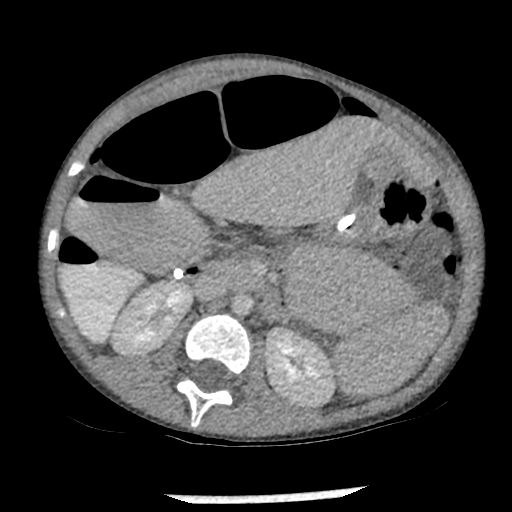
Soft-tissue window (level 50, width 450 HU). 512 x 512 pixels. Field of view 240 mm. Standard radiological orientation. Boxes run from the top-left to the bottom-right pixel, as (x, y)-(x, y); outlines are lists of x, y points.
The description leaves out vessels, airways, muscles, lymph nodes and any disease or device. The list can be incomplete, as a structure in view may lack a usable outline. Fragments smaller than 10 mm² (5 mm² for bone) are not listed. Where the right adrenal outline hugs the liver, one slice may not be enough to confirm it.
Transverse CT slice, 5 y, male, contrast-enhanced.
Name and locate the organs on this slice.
Spinal canal: (193, 360)-(225, 391)
Liver: outline (345, 117) (366, 118) (390, 128) (426, 162) (433, 174) (432, 182) (421, 184) (386, 146) (375, 144) (368, 146) (361, 155) (359, 167) (351, 179) (344, 211) (321, 221) (298, 225) (256, 224) (214, 216) (191, 203) (190, 194) (194, 188) (236, 158) (299, 140)
Gallbladder: (348, 169)-(376, 208)
Stomach: outline (374, 146) (383, 146) (427, 193) (429, 208) (425, 219) (413, 232) (398, 239) (347, 242) (318, 237) (314, 233) (316, 226) (359, 210) (378, 192) (377, 180) (362, 164) (365, 152)
Pancreas: (208, 256)-(261, 291)
Duodenum: (168, 261)-(208, 281); (254, 289)-(281, 313)
Small intestine: outline (436, 179) (451, 202) (461, 241) (462, 277) (457, 306) (452, 314) (443, 306) (416, 299) (399, 271) (370, 248) (373, 242) (408, 238) (423, 225) (431, 207) (429, 187)
Large intestine: outline (257, 74) (322, 80) (339, 94) (341, 109) (332, 120) (315, 131) (258, 150) (234, 148) (224, 162) (201, 179) (164, 188) (164, 193) (185, 202) (204, 218) (211, 231) (212, 247) (206, 255) (176, 265) (162, 275) (143, 272) (146, 280) (117, 312) (107, 338) (101, 343) (90, 341) (70, 313) (57, 269) (57, 250) (64, 234) (64, 213) (82, 180) (100, 169) (88, 164) (89, 156) (119, 125) (148, 108) (200, 88) (212, 88); outline (286, 239) (341, 244) (365, 250) (390, 264) (417, 302) (447, 311) (450, 319) (447, 333) (407, 381) (389, 393) (375, 397) (354, 396) (340, 389) (332, 357) (342, 337) (300, 320) (287, 307) (284, 273) (272, 254) (274, 244)
Right kidney: outline (163, 280) (183, 282) (191, 288) (192, 300) (187, 311) (168, 337) (155, 349) (139, 355) (127, 355) (116, 351) (112, 347) (111, 336) (121, 311) (138, 292)
Left kidney: outline (273, 327) (286, 328) (300, 334) (322, 350) (335, 379) (334, 392) (327, 402) (318, 406) (303, 405) (284, 397) (272, 387) (267, 374) (265, 348) (267, 333)
Bones: (48, 230)-(57, 250); (69, 162)-(83, 175); outline (186, 380) (193, 382) (204, 393) (212, 393) (225, 390) (230, 395) (232, 401) (229, 404) (212, 404) (201, 415) (198, 424) (193, 426) (192, 409) (190, 401) (188, 397) (177, 388) (177, 385) (181, 381); outline (216, 315) (229, 316) (236, 320) (245, 330) (249, 342) (249, 358) (245, 367) (238, 373) (232, 371) (219, 359) (213, 357) (192, 359) (186, 351) (186, 340) (190, 330) (200, 320)
Skin surface: outline (229, 53) (262, 54) (290, 60) (400, 103) (445, 139) (472, 184) (481, 210) (486, 244) (485, 285) (479, 313) (464, 349) (445, 379) (425, 400) (397, 417) (342, 435) (303, 441) (242, 444) (199, 437) (153, 423) (105, 396) (73, 366) (52, 333) (38, 289) (38, 235) (48, 193) (64, 159) (92, 121) (131, 88) (177, 64)